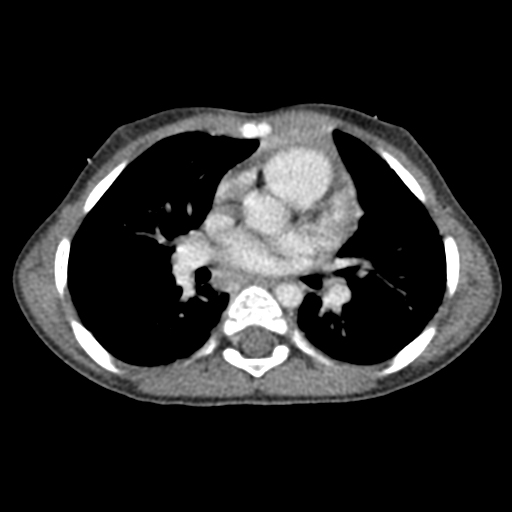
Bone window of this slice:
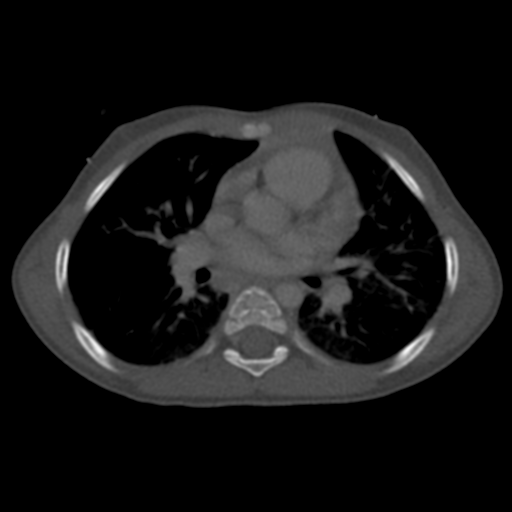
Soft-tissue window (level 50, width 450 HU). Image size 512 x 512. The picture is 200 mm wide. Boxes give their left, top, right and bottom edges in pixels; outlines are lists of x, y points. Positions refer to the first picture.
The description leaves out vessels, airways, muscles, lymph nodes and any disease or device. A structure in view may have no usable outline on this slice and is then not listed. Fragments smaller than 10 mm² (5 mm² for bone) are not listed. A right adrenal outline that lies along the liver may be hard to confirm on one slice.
Pediatric CT, axial slice, male, younger than 2 years, with intravenous and oral contrast.
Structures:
- Right lung: outline (188, 132) (257, 141) (256, 148) (248, 156) (222, 175) (211, 206) (198, 226) (170, 240) (159, 232) (155, 235) (160, 244) (171, 248) (169, 264) (175, 285) (181, 289) (181, 302) (196, 295) (196, 271) (205, 268) (209, 272) (207, 283) (219, 294) (225, 294) (227, 303) (206, 339) (189, 354) (156, 365) (130, 363) (106, 349) (83, 323) (68, 286) (70, 248) (89, 212) (135, 159) (161, 140)
- Esophagus: left=236, top=274, right=270, bottom=289
- Spinal canal: outline (251, 325) (257, 325) (264, 328) (268, 331) (271, 336) (271, 346) (269, 350) (263, 355) (250, 355) (244, 352) (239, 345) (238, 338) (240, 334) (248, 326)
- Left lung: outline (337, 131) (362, 142) (396, 174) (433, 222) (445, 257) (445, 285) (432, 316) (418, 334) (398, 351) (373, 363) (355, 363) (330, 355) (315, 345) (299, 324) (300, 306) (310, 294) (320, 301) (319, 316) (330, 313) (340, 318) (344, 306) (352, 298) (352, 290) (341, 272) (354, 266) (357, 268) (355, 276) (361, 279) (374, 268) (365, 257) (338, 255) (357, 231) (365, 212) (354, 180) (334, 140)
- Bones: left=54, top=238, right=69, bottom=294; outline (72, 321) (82, 326) (102, 347) (108, 354) (111, 364) (117, 371) (112, 371) (105, 368) (90, 356) (77, 340) (72, 327); outline (122, 163) (124, 163) (124, 165) (119, 173) (95, 203) (87, 211) (85, 211) (84, 206) (92, 190) (110, 172); outline (280, 345) (283, 345) (288, 349) (286, 357) (280, 363) (272, 366) (259, 376) (255, 376) (245, 369) (230, 363) (226, 360) (223, 354) (226, 349) (230, 348) (238, 352) (245, 359) (268, 358) (272, 355) (274, 349); outline (251, 286) (257, 286) (265, 290) (271, 300) (279, 307) (281, 311) (280, 317) (284, 320) (287, 327) (283, 333) (258, 324) (249, 324) (229, 335) (224, 331) (225, 322) (231, 318) (228, 315) (231, 304) (243, 290); left=241, top=123, right=269, bottom=136; left=293, top=332, right=315, bottom=355; outline (383, 152) (392, 156) (411, 174) (421, 188) (425, 198) (423, 200) (420, 199) (403, 181) (384, 157) (382, 154); outline (432, 327) (434, 329) (433, 335) (423, 350) (415, 358) (399, 369) (388, 373) (384, 373) (384, 371) (393, 364) (396, 356) (407, 345) (427, 329); left=445, top=237, right=459, bottom=293
- Skin surface: outline (299, 103) (348, 108) (404, 130) (429, 156) (485, 238) (499, 272) (499, 300) (487, 326) (461, 354) (420, 381) (363, 400) (193, 406) (143, 401) (108, 389) (74, 370) (42, 341) (16, 298) (13, 277) (18, 256) (91, 157) (115, 131) (141, 118) (177, 108) (255, 111)